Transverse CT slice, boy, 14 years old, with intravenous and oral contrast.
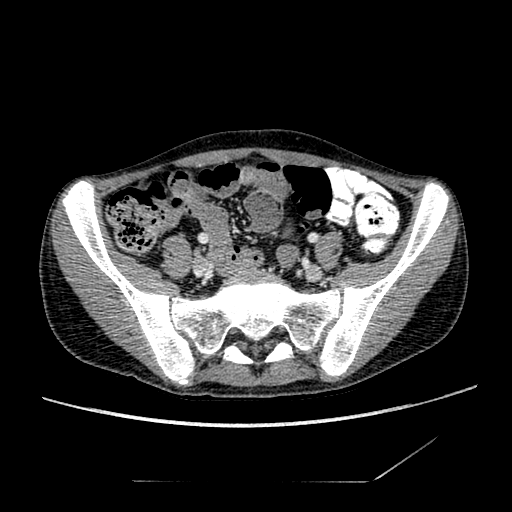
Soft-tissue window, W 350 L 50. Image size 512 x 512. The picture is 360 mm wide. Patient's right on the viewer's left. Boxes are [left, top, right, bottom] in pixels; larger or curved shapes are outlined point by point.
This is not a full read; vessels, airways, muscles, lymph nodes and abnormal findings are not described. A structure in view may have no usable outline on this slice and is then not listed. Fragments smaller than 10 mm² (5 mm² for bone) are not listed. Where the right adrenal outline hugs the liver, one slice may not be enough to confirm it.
On this slice:
| Label | Position |
|---|---|
| Large intestine | outline 153,180 165,184 181,199 182,212 175,225 160,236 147,253 138,257 129,255 115,245 113,230 106,219 104,207 107,199 115,191; [355, 191, 398, 255] |
| Small intestine | outline 239,160 347,168 373,180 393,195 395,201 379,190 368,189 356,198 347,227 318,219 298,236 297,218 287,199 283,202 280,224 270,231 255,233 247,230 250,216 242,202 245,194 254,188 252,185 244,184 224,198 208,195 206,201 226,210 231,240 239,246 257,248 264,256 260,265 219,275 207,255 210,236 195,217 186,213 182,197 171,189 159,172 167,168 208,168; [275, 244, 299, 268] |
| Skeleton | outline 81,181 93,189 100,233 113,265 136,289 168,296 170,313 174,302 172,298 203,300 231,285 277,283 299,294 337,290 339,317 343,312 345,287 370,286 397,265 408,244 426,186 439,186 448,199 441,221 428,242 378,302 355,355 343,372 329,374 322,367 320,358 328,332 338,316 327,322 307,353 298,351 287,329 277,324 257,338 232,326 216,353 206,357 182,329 174,326 187,342 192,358 192,370 184,378 187,382 180,383 164,372 127,298 90,257 75,234 63,200; [224, 346, 252, 363]; outline 280,343 285,343 291,347 292,352 289,355 289,357 276,361 265,361 266,358 |
| Outer skin contour | outline 259,129 309,134 394,170 432,176 450,188 463,219 469,268 463,305 449,332 419,355 350,387 311,395 239,401 169,395 133,379 88,365 71,355 52,331 46,317 39,273 44,226 60,190 81,176 119,170 201,136 |